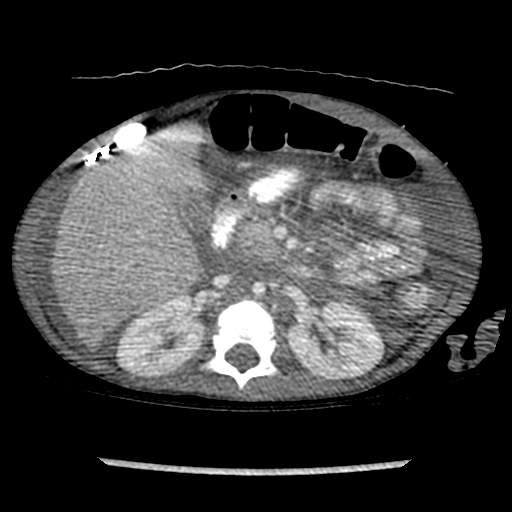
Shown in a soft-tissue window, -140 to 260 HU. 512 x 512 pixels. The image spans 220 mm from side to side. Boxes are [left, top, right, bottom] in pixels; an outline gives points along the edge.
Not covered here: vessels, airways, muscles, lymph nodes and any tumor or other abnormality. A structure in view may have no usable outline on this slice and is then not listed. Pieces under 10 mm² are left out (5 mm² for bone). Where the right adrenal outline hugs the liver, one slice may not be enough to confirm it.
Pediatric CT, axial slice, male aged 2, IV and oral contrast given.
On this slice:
Spinal canal: [225, 344, 259, 369]. The liver is at outline 189,119 199,121 204,129 200,153 210,189 205,193 181,190 176,195 176,205 179,219 201,261 201,277 194,287 129,316 108,334 96,352 90,352 72,333 54,293 50,275 54,237 70,193 80,175 94,162 116,154 171,124; 43.6 cm². Gallbladder: [178, 192, 211, 234]; 2.1 cm². The stomach is at [243, 162, 312, 207]; 4.2 cm². The pancreas is at [236, 215, 283, 262]; 3.0 cm². Duodenum: outline 240,182 243,183 241,190 246,199 252,205 261,208 261,211 246,217 239,224 235,231 233,247 230,250 217,251 213,248 210,240 210,225 214,207 220,197 227,190; [285, 262, 314, 281]; 4.2 cm². Small intestine at outline 322,179 351,179 372,185 390,185 420,208 425,219 429,253 425,268 415,275 353,290 336,285 329,272 334,257 364,240 383,234 374,224 350,213 312,214 307,206 308,193; 15.6 cm². Large intestine at outline 245,91 279,94 368,128 370,131 358,159 350,163 329,153 291,147 277,151 236,151 218,146 208,130 211,106 224,94; [374, 142, 418, 180]; [391, 279, 438, 321]; 19.4 cm². Right kidney: outline 180,295 191,296 191,316 205,325 203,341 198,351 181,367 163,376 143,378 122,370 116,362 116,352 130,322; 9.5 cm². Left kidney: outline 331,301 354,304 364,310 373,322 383,342 384,353 381,361 371,371 343,380 324,379 307,371 292,353 286,341 286,332 297,322 302,322 309,328 324,351 334,351 343,338 324,324 321,315 324,305; 9.2 cm². The bones are at outline 244,300 259,304 271,318 274,333 271,338 275,341 275,346 269,360 275,371 251,377 240,387 231,375 220,373 208,367 208,364 216,354 213,337 219,333 220,314 231,305 with a hole 237,343 250,345 260,356 260,362 242,374 225,359 225,353. Skin surface: outline 235,88 295,92 310,98 343,100 382,114 432,152 455,175 467,193 481,236 481,269 475,292 468,308 426,353 398,377 352,395 327,394 298,399 221,400 197,395 148,393 116,385 68,364 44,340 26,314 12,277 12,242 29,199 48,175 85,142 138,114 209,92.